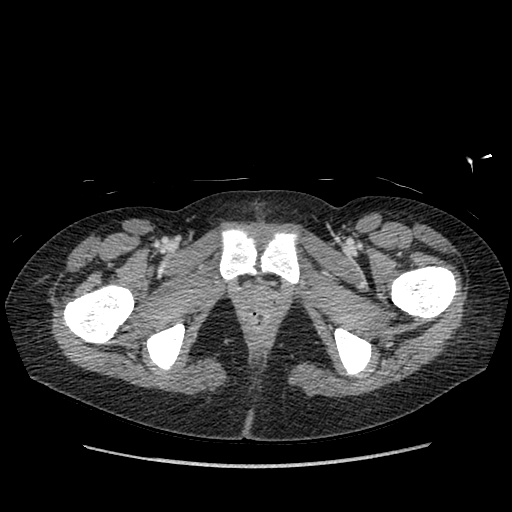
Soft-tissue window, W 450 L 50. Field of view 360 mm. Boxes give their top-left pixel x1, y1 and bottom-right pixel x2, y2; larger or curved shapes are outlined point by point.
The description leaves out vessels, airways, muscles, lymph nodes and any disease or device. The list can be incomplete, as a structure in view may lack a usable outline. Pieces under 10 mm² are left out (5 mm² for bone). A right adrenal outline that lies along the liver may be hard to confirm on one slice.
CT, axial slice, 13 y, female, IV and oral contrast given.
Outlined structures:
Rectum: x1=249 y1=310 x2=269 y2=339
Upper right femur: outline [109, 286, 122, 287, 130, 293, 133, 300, 132, 310, 109, 339, 102, 343, 87, 341, 70, 329, 64, 319, 64, 310, 71, 301]
Upper left femur: outline [425, 267, 445, 268, 452, 274, 455, 282, 454, 293, 450, 301, 439, 313, 431, 317, 411, 314, 399, 307, 392, 299, 392, 284, 399, 276]
Remaining bones: x1=147 y1=323 x2=184 y2=370; x1=220 y1=229 x2=256 y2=280; x1=261 y1=233 x2=299 y2=283; x1=334 y1=328 x2=371 y2=374
Body surface (skin): outline [226, 190, 290, 190, 336, 205, 366, 196, 401, 196, 438, 208, 467, 224, 492, 250, 510, 282, 510, 294, 499, 332, 485, 366, 427, 405, 388, 423, 335, 437, 291, 442, 203, 439, 162, 431, 77, 401, 33, 378, 16, 344, 6, 299, 21, 269, 44, 243, 67, 226, 99, 212, 129, 206, 174, 210]